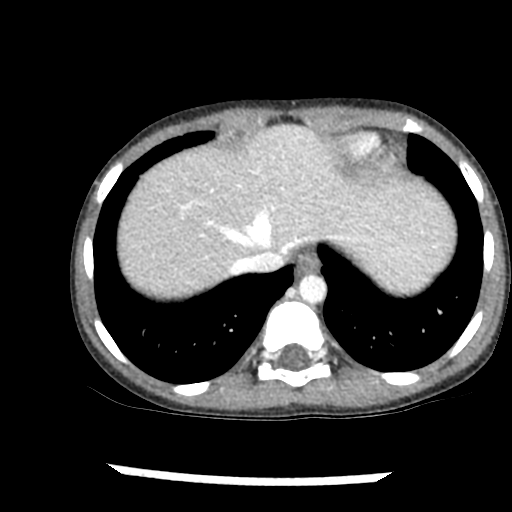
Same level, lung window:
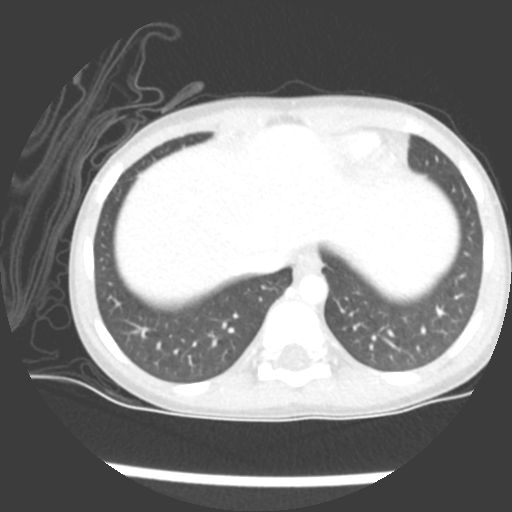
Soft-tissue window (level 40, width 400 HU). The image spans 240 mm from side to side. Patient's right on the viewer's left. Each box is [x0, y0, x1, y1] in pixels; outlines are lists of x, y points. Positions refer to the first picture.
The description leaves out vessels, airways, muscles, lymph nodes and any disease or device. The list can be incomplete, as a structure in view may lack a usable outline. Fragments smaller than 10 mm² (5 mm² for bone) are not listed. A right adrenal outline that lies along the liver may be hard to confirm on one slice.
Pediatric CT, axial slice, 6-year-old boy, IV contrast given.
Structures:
- Right lung: outline 195,132 208,132 211,136 200,143 182,147 140,171 123,200 115,223 113,250 117,271 125,285 154,306 179,308 239,278 271,274 290,267 292,279 269,306 259,330 230,367 202,381 176,383 155,377 139,367 106,328 96,300 94,235 104,201 120,175 153,148
- Liver: outline 282,123 319,130 327,137 331,151 350,164 375,172 408,171 433,188 449,209 455,225 453,249 442,269 436,273 423,255 408,248 387,249 361,265 335,241 313,239 300,243 286,255 272,249 242,255 210,285 190,293 159,297 135,286 120,263 117,236 124,208 139,179 154,166 184,150 227,141
- Spinal canal: outline 291,344 298,344 306,350 310,358 310,363 306,368 298,371 290,371 282,367 277,362 277,359 282,350
- Esophagus: [297, 250, 319, 273]
- Left lung: outline 411,135 420,136 438,148 455,165 473,195 481,225 481,280 475,306 463,330 440,355 412,369 383,371 355,359 326,324 324,304 328,297 328,282 322,272 325,264 319,251 324,248 336,254 382,296 396,302 409,302 423,296 448,271 460,244 460,225 444,192 423,173 410,168 408,141
- Heart: outline 353,130 370,130 377,133 397,159 398,165 392,170 373,170 352,163 339,156 333,150 330,139 338,134
- Spleen: outline 392,250 406,250 422,257 433,272 432,279 422,288 407,296 396,295 383,288 364,270 364,266 376,256
- Skeleton: [84, 240, 93, 274]; [96, 322, 123, 359]; [97, 165, 121, 200]; [176, 382, 207, 395]; outline 264,363 267,363 273,369 280,368 293,372 309,368 316,364 324,364 329,368 329,373 325,377 311,379 302,385 291,385 279,379 262,379 258,373 258,369; outline 285,302 300,302 314,313 323,339 321,345 323,353 321,355 311,352 296,342 288,343 270,355 266,355 264,337 269,316 277,306; [384, 372, 417, 385]; [405, 120, 419, 131]; outline 477,314 481,315 481,321 478,328 469,341 458,352 453,353 452,351 456,343 472,319; [461, 163, 483, 199]; [484, 233, 493, 268]
- Outer skin contour: outline 310,97 373,98 409,106 443,126 477,162 510,231 510,302 487,359 470,377 451,389 397,411 366,417 273,421 197,417 170,411 132,393 112,378 92,356 81,337 72,306 70,266 74,235 94,182 127,143 169,115 233,99